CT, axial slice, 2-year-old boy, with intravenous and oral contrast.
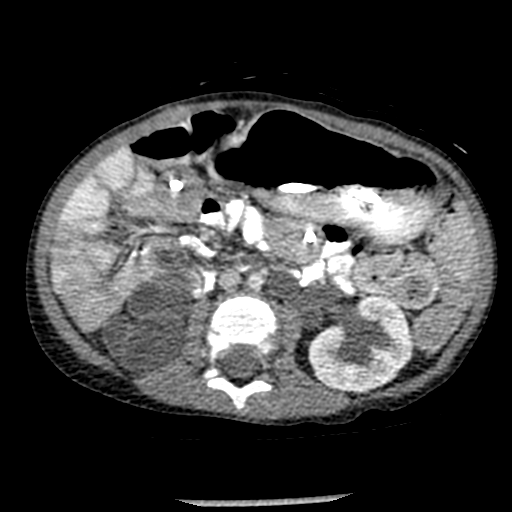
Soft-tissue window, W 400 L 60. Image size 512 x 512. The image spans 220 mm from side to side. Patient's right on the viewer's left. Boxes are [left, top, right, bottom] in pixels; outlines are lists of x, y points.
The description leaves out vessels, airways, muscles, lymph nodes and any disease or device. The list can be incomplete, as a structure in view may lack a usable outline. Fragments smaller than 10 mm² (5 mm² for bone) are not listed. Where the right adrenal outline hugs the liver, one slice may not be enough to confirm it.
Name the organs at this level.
Small intestine, right kidney, large intestine, stomach and left kidney.
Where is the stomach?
Outline 273,107 297,110 340,131 379,142 400,154 420,158 430,164 443,185 442,203 436,220 415,242 395,243 341,223 274,211 250,194 213,180 208,169 213,152 235,139 253,116.
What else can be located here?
Small intestine: outline 123,145 132,156 157,173 179,167 194,168 212,185 244,198 265,212 336,224 358,230 381,242 420,248 437,270 436,293 424,306 408,309 382,293 349,295 325,277 318,277 309,286 301,287 292,275 294,264 291,261 207,225 165,223 134,217 114,200 109,211 106,239 120,249 120,254 111,271 112,276 138,239 153,234 194,234 211,250 219,252 212,260 218,272 217,288 209,297 196,299 185,288 167,279 149,277 138,280 129,288 122,309 106,318 96,331 88,333 74,323 54,293 48,261 50,237 58,214 78,181
Right kidney: outline 143,280 171,283 185,291 192,303 178,356 158,369 137,375 114,361 99,330 110,317 124,311 131,290
Large intestine: outline 217,106 242,108 243,124 235,137 216,146 201,163 173,165 157,171 135,156 127,146 127,142 132,138 179,121 201,109; outline 447,184 459,190 473,217 481,252 481,276 471,307 455,337 437,352 425,357 416,346 411,322 438,295 439,271 424,244 424,233 435,225 441,215
Left kidney: outline 369,296 387,298 402,310 409,327 413,354 396,376 377,387 350,391 327,385 314,372 308,350 312,340 330,326 337,323 343,326 340,353 356,365 368,362 370,346 384,349 390,346 388,334 374,321 361,317 357,311 358,304
Bones: outline 212,369 216,370 216,376 218,378 223,378 239,389 257,380 260,380 268,384 271,388 266,391 251,393 245,398 243,406 238,408 234,403 234,400 224,390 212,388 207,384 209,378 206,377 205,374; outline 237,296 257,298 269,306 275,318 276,326 273,332 269,334 270,347 264,352 253,343 231,342 226,348 219,350 213,358 211,355 212,346 208,339 208,335 212,330 212,318 221,303
Skin surface: outline 230,90 257,90 292,101 319,102 382,120 443,151 475,187 495,236 497,278 494,296 471,349 456,370 431,392 404,407 369,413 343,424 264,426 161,413 118,401 72,380 43,351 28,315 25,265 36,214 54,180 81,150 111,128 169,102